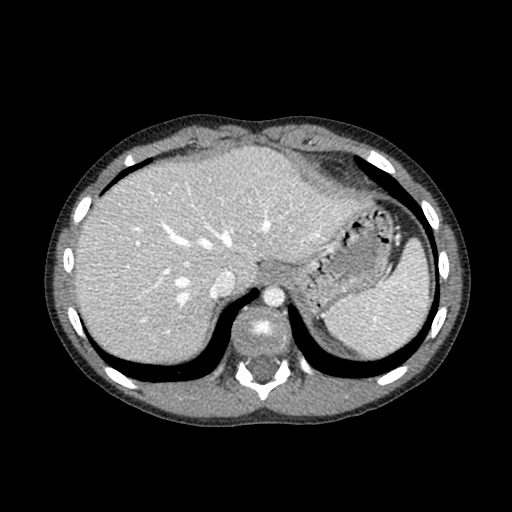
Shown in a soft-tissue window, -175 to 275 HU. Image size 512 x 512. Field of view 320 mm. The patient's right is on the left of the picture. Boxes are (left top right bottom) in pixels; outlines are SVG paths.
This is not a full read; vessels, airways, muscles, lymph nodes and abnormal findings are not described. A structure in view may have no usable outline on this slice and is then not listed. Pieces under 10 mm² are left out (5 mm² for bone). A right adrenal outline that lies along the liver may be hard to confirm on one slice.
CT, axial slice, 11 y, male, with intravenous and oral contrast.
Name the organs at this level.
Liver, right lung, spinal canal, esophagus, left lung, stomach and spleen.
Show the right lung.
Outline M252 291H255L256 295L237 310L231 322L229 338L219 360L210 371L199 377L188 376L183 379H158L155 381L139 379L117 369L103 356L105 354L125 362L143 366L176 368L179 374L180 368L193 362L207 348L224 311Z.
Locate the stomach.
Outline M374 207L387 210L393 222L392 241L383 274L370 287L336 295L316 317L300 293L297 283L299 273L355 218Z.
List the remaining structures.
- Liver: outline M247 146L267 148L284 156L303 182L316 192L343 200L367 198L373 203L345 222L301 263L274 258L258 260L253 278L215 303L201 345L185 359L166 364L149 363L120 357L102 347L86 325L76 288L80 234L95 204L116 184L153 164H202Z
- Spinal canal: outline M255 354H270L274 356L276 360V370L270 379L259 380L251 372L248 365L251 357Z
- Esophagus: outline M266 261H274L288 264L292 267V273L285 279L268 282L260 286L258 283V268L261 263Z
- Left lung: outline M291 307L295 309L310 338L322 351L334 358L359 364L378 362L407 346L423 330L432 310L433 313L420 343L399 364L386 371L372 375L346 377L321 371L306 358L294 338L290 321Z; outline M359 159L389 175L411 197L419 207L426 220V228L416 214L407 205L392 195L387 189L374 180L358 164L357 161Z
- Spleen: outline M410 237L420 241L427 265V307L418 326L404 343L382 356L368 357L335 337L325 323V314L339 298L382 285L396 269Z
- Bones: (63 248 74 272); (68 308 82 335); outline M85 197L90 198L88 210L85 215L79 221L76 222L73 216L75 210L78 204Z; outline M106 368H111L119 372L130 380L135 387H126L114 381L106 373Z; (125 155 134 165); outline M283 361H285L287 364L289 375L284 382L273 387L264 399H261L254 389L243 385L236 378L239 365L240 363H242L251 374L252 378L250 380L252 382L260 385L267 384L275 379L274 376Z; (253 320 271 333); (301 359 310 372); outline M372 151L376 152L385 158L391 164L394 171L391 173L370 162L367 158L370 152Z; outline M403 366L406 367V370L397 379L387 384H380L378 382V380L382 376Z; outline M423 201L427 202L433 208L437 215V228H434L428 221L422 208Z; outline M442 308H445L446 310L443 323L436 334L432 337V323L438 311Z; (438 252 448 278)
- Skin surface: outline M192 114L243 120L315 116L345 122L383 137L427 174L459 225L469 260L471 282L467 310L457 336L443 361L425 380L380 407L338 421L312 425L256 423L202 427L169 421L141 411L107 392L77 365L52 324L44 293L46 255L60 211L80 179L119 142L154 124Z